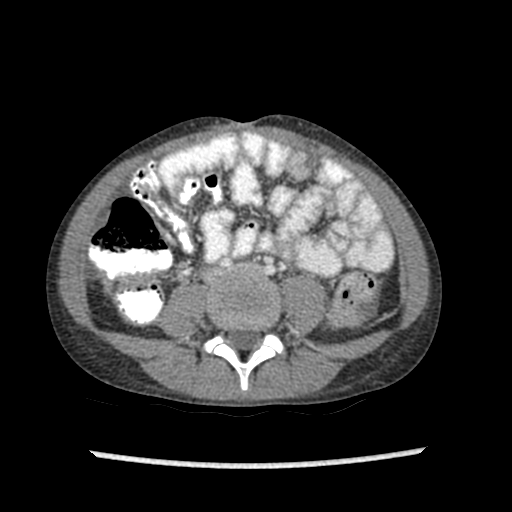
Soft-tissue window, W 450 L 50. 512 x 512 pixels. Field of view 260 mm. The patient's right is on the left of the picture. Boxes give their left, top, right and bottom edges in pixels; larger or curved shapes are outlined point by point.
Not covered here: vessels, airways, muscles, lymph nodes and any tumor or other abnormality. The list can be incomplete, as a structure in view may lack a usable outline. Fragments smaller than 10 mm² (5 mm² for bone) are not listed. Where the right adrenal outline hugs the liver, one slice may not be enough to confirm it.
Axial CT image, 9 y, girl, IV and oral contrast given.
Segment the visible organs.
- Large bowel: outline (122, 194) (132, 196) (146, 206) (172, 253) (172, 264) (159, 281) (164, 292) (163, 307) (152, 322) (142, 327) (132, 326) (120, 316) (88, 253) (88, 241) (107, 202); outline (358, 271) (369, 272) (377, 281) (379, 287) (379, 310) (372, 320) (360, 327) (341, 331) (332, 330) (326, 324) (326, 314) (336, 287) (345, 275)
- Small bowel: outline (233, 130) (248, 130) (320, 154) (353, 171) (377, 202) (389, 227) (395, 251) (390, 270) (377, 274) (362, 267) (349, 266) (334, 278) (328, 278) (293, 267) (267, 254) (229, 255) (205, 262) (199, 216) (207, 209) (224, 207) (235, 211) (232, 232) (249, 219) (258, 222) (261, 232) (269, 229) (275, 233) (278, 229) (277, 216) (267, 208) (245, 206) (232, 200) (231, 171) (228, 168) (221, 175) (222, 201) (215, 202) (207, 191) (200, 189) (183, 208) (182, 216) (193, 229) (196, 239) (196, 252) (193, 258) (189, 257) (153, 210) (125, 188) (126, 181) (137, 167) (154, 158) with a hole (260, 165) (270, 178) (285, 172) (297, 181) (311, 176) (315, 182) (303, 192) (276, 185) (264, 205) (256, 173)
- Bone: outline (267, 335) (275, 336) (280, 341) (282, 349) (279, 353) (276, 352) (273, 356) (259, 362) (250, 370) (247, 376) (247, 388) (244, 390) (241, 387) (240, 375) (230, 362) (224, 357) (214, 353) (212, 350) (208, 352) (205, 348) (205, 344) (209, 340) (219, 336) (223, 340) (222, 342) (233, 350) (237, 359) (244, 364) (247, 363) (254, 352) (260, 348)
- Body surface (skin): outline (271, 115) (302, 118) (343, 138) (382, 168) (415, 208) (435, 248) (441, 276) (439, 318) (431, 343) (420, 361) (394, 383) (363, 395) (314, 405) (260, 407) (211, 407) (149, 397) (119, 389) (86, 372) (60, 343) (52, 325) (46, 296) (46, 272) (52, 242) (76, 197) (120, 153) (174, 124) (201, 117) (251, 120)